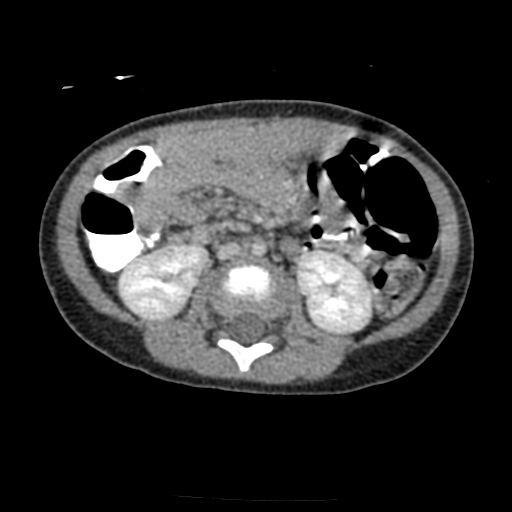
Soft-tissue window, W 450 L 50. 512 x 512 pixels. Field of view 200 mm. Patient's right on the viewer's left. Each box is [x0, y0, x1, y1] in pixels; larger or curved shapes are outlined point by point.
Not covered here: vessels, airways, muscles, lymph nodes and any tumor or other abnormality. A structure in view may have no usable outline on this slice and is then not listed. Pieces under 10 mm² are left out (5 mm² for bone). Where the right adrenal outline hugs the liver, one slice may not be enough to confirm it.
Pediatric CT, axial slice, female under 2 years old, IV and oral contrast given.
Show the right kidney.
Outline 180,244 200,246 208,253 185,304 175,315 166,319 149,320 138,316 125,305 118,292 118,282 123,270 145,254.
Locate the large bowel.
Outline 135,145 151,146 163,164 153,170 144,182 123,183 115,192 134,208 141,234 147,235 157,230 160,234 153,247 132,258 119,270 108,272 94,262 80,225 78,208 98,172; outline 388,154 405,156 417,167 435,200 440,228 423,287 398,315 382,321 375,310 368,276 347,253 328,249 321,243 350,244 371,223 363,197 364,174 372,163.
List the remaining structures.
- Small bowel: outline 282,120 334,128 391,149 363,170 360,195 368,222 353,239 321,240 318,247 289,256 279,249 278,243 296,228 297,223 284,213 250,212 245,217 251,228 247,234 223,231 199,242 166,244 161,227 142,231 136,207 118,192 124,185 144,184 165,164 154,144 162,136
- Left kidney: outline 312,250 341,256 364,277 370,291 372,313 367,324 361,329 346,334 333,334 321,329 311,320 306,308 306,296 298,287 297,266 300,257
- Bone: outline 221,339 228,339 234,341 245,348 248,348 257,343 265,342 270,344 272,346 272,349 255,358 249,364 247,370 242,371 240,370 235,358 226,349 218,345 218,342; outline 244,266 256,266 266,271 268,274 269,282 267,291 265,294 261,294 260,295 262,296 259,299 253,293 247,293 243,295 233,294 225,286 225,283 229,279 229,272 234,268 240,268
- Body surface (skin): outline 243,99 321,101 384,120 415,140 457,186 465,202 473,234 471,276 453,325 434,351 414,369 384,383 335,394 281,395 195,387 160,379 114,361 79,337 60,314 42,272 39,230 48,196 66,166 100,137 140,118 201,104